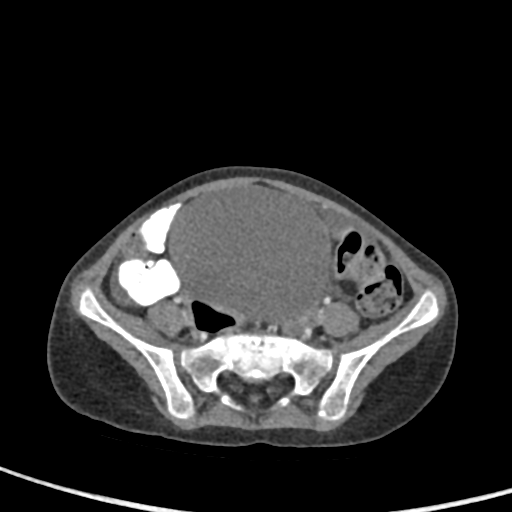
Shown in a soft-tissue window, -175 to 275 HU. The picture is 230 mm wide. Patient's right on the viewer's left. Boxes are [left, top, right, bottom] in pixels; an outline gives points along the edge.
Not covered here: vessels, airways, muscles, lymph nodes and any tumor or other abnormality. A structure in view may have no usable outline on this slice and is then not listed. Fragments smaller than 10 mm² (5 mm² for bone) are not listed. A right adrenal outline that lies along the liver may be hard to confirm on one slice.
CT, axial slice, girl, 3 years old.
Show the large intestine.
Outline 133,231 138,231 140,233 145,250 140,255 123,259 120,262 117,270 120,285 136,305 134,308 128,308 116,303 112,297 110,291 110,271 117,254; outline 188,296 194,296 243,317 245,319 245,326 237,330 220,334 209,334 194,328 189,324 186,314 185,302; outline 350,227 357,228 374,240 382,248 387,259 396,263 401,270 403,298 400,305 386,315 373,318 363,316 354,302 356,283 353,280 338,280 332,275 334,251 343,232; about 14.0 cm² on this slice.
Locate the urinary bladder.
Outline 236,184 257,184 303,200 314,209 327,230 330,240 327,280 316,307 303,319 291,323 264,322 207,301 186,286 174,265 168,236 177,214 197,196; about 35.9 cm² on this slice.
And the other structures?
- Small intestine: outline 181,200 184,202 174,215 165,239 166,250 181,287 177,292 149,306 141,306 120,282 119,267 123,261 141,256 146,252 144,238 138,229 140,225 157,209; about 7.5 cm² on this slice
- Skeleton: outline 86,291 93,295 103,311 128,334 147,344 165,348 171,352 175,373 189,395 192,404 192,410 186,417 178,417 171,413 165,391 146,356 119,332 88,317 81,311 80,301; outline 238,335 289,338 316,350 326,350 331,355 331,366 315,386 304,394 295,391 294,376 284,370 269,377 249,377 231,369 223,369 215,378 215,388 204,390 183,367 183,352 217,338; [222, 396, 240, 410]; [281, 398, 287, 405]; outline 426,293 430,293 435,299 437,306 436,315 426,323 406,329 382,344 359,371 351,387 342,415 335,419 323,417 319,412 322,399 336,377 342,356 360,350 385,337 404,321
- Outer skin contour: outline 227,166 280,168 323,182 368,210 432,259 446,274 457,303 453,358 436,394 401,427 378,439 344,447 213,447 117,429 79,413 60,397 48,370 48,331 58,293 72,267 108,231 159,192 199,172